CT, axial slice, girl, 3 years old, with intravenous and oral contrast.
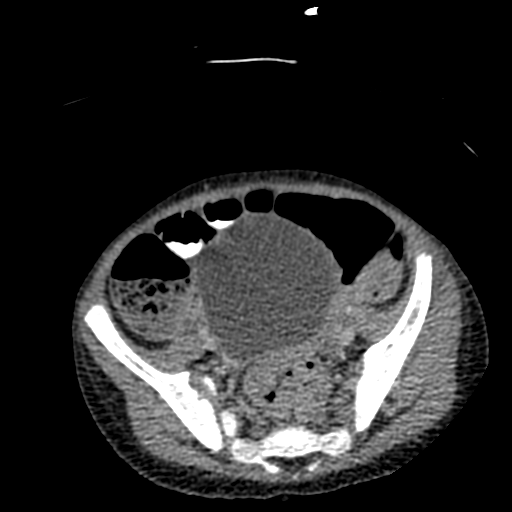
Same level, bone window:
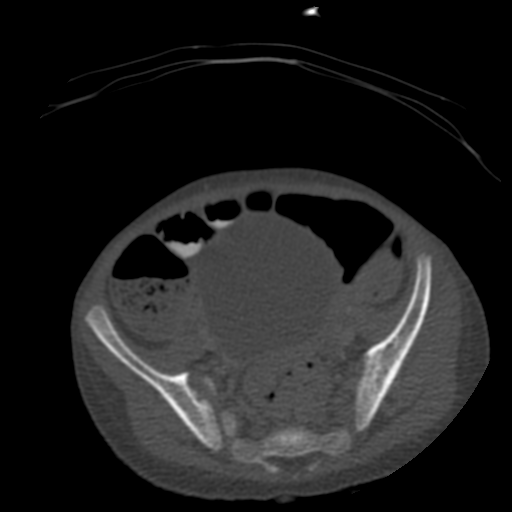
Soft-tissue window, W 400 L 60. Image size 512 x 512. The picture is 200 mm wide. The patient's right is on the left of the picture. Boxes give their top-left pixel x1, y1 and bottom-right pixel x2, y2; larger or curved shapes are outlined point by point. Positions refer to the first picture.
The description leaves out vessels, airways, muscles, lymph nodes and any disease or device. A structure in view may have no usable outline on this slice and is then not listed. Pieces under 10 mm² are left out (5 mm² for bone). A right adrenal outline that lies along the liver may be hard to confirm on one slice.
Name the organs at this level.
Large intestine, small intestine, urinary bladder and rectum.
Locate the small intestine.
Outline [264, 187, 317, 188, 368, 200, 384, 210, 399, 227, 405, 240, 405, 255, 400, 259, 383, 253, 352, 285, 345, 287, 326, 244, 303, 226, 276, 213, 258, 211, 240, 215, 188, 256, 174, 251, 154, 229, 157, 220, 190, 204, 228, 192]; 17.0 cm².
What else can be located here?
- Large intestine: outline [142, 232, 154, 235, 191, 267, 195, 322, 174, 339, 144, 341, 138, 338, 124, 323, 112, 301, 108, 282, 110, 266, 119, 251]; x1=356 y1=257 x2=402 y2=304; 13.4 cm²
- Urinary bladder: outline [254, 215, 278, 218, 306, 231, 327, 254, 337, 278, 338, 295, 327, 324, 310, 341, 272, 355, 232, 362, 217, 350, 204, 328, 196, 298, 196, 272, 200, 256, 221, 233, 237, 221]; 24.7 cm²
- Rectum: outline [295, 351, 314, 352, 325, 359, 331, 373, 329, 397, 324, 410, 309, 421, 276, 421, 263, 415, 248, 401, 242, 378, 245, 371, 257, 362]; 7.9 cm²
- Bones: outline [96, 305, 103, 307, 118, 335, 147, 364, 162, 373, 175, 374, 184, 371, 189, 373, 187, 382, 199, 394, 197, 398, 206, 399, 211, 405, 221, 436, 220, 448, 215, 451, 202, 443, 159, 392, 120, 361, 100, 341, 85, 320, 87, 313]; x1=221 y1=412 x2=235 y2=436; outline [300, 427, 318, 438, 331, 432, 345, 430, 349, 436, 351, 447, 345, 451, 346, 455, 341, 453, 338, 456, 321, 449, 301, 455, 263, 456, 261, 458, 263, 462, 277, 468, 277, 471, 273, 473, 268, 471, 262, 463, 248, 463, 234, 457, 231, 448, 236, 439, 243, 444, 259, 447, 264, 444, 263, 440, 274, 432, 287, 428, 298, 429]; x1=308 y1=464 x2=316 y2=470; outline [421, 254, 430, 256, 432, 269, 430, 299, 424, 321, 375, 414, 368, 425, 358, 431, 357, 412, 354, 407, 356, 385, 364, 369, 364, 354, 383, 339, 402, 316, 414, 285, 416, 259]
- Skin surface: outline [266, 170, 307, 170, 334, 176, 363, 190, 435, 236, 457, 261, 481, 305, 487, 328, 485, 365, 471, 393, 451, 420, 418, 453, 380, 477, 334, 491, 291, 499, 214, 499, 180, 493, 149, 481, 129, 467, 96, 426, 80, 392, 74, 367, 74, 304, 84, 279, 94, 265, 133, 226, 173, 194, 206, 178]